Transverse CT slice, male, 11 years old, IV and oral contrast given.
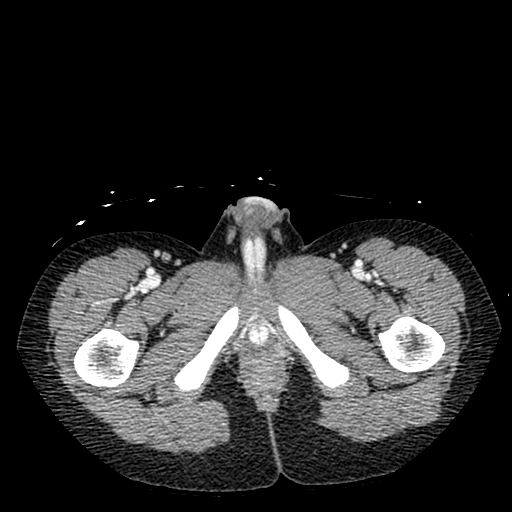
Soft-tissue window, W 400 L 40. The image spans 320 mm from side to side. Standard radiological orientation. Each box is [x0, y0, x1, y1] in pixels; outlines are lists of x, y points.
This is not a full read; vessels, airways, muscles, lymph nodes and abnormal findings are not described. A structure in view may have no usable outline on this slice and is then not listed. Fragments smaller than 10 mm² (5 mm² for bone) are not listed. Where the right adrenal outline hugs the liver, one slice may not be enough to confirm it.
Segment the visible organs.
| Label | Position |
|---|---|
| Right proximal femur | outline 106,328 113,328 128,338 136,340 139,344 136,361 127,380 120,385 109,388 86,383 78,375 73,365 74,354 81,343 |
| Left proximal femur | outline 404,315 434,328 441,335 444,342 444,350 440,359 428,369 416,373 405,373 394,368 387,361 378,338 379,332 386,331 396,319 |
| Other bones | outline 233,307 236,307 238,310 237,324 210,364 203,381 195,389 182,390 175,383 175,377 181,369 200,352 219,320; outline 280,306 290,311 299,320 314,345 321,352 347,369 348,378 343,384 332,388 325,385 317,376 310,361 283,328 278,314 278,308 |
| Skin surface | outline 248,196 260,196 279,206 307,239 317,238 352,222 378,218 400,218 429,224 461,248 483,281 499,321 497,338 487,363 472,391 446,425 416,454 392,471 351,483 314,486 282,480 248,491 183,491 151,485 125,475 87,447 58,417 32,379 18,347 20,325 36,283 64,248 90,236 128,231 155,232 198,245 209,236 233,203 |